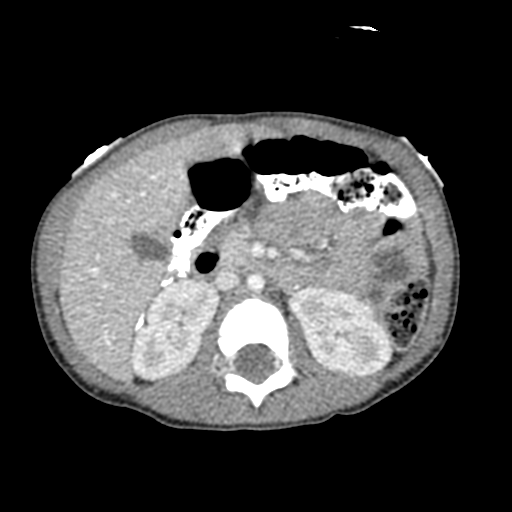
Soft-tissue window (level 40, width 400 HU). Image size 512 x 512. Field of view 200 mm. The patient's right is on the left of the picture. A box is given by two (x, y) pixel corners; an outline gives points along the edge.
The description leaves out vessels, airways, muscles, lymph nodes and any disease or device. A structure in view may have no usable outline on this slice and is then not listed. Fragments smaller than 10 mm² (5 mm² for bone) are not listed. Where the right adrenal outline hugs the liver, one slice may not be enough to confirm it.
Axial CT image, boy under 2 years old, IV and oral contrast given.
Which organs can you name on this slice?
Liver, gallbladder, right kidney, large intestine, duodenum, pancreas, small intestine, spinal canal and left kidney.
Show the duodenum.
Outline (225, 218) (230, 218) (233, 222) (233, 226) (232, 228) (225, 230) (217, 240) (217, 249) (222, 256) (221, 267) (218, 273) (211, 278) (195, 278) (192, 273) (192, 251) (199, 246) (212, 230); 2.0 cm².
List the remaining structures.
Liver: outline (228, 123) (254, 123) (279, 130) (283, 135) (246, 133) (226, 153) (189, 160) (184, 168) (188, 200) (166, 237) (160, 239) (140, 228) (130, 234) (132, 252) (143, 260) (162, 262) (164, 270) (156, 293) (139, 311) (131, 326) (128, 356) (132, 377) (128, 381) (119, 381) (96, 367) (78, 349) (66, 326) (59, 294) (59, 274) (75, 210) (86, 191) (104, 173) (168, 140) (200, 128); 30.8 cm²
Gallbladder: (131, 231)-(168, 260); 1.2 cm²
Right kidney: outline (182, 280) (212, 284) (218, 292) (215, 310) (201, 334) (192, 359) (184, 368) (158, 379) (145, 379) (133, 370) (134, 340) (140, 328) (149, 324) (147, 313) (153, 299) (167, 287); 8.9 cm²
Large intestine: (134, 311)-(145, 332); outline (295, 132) (321, 139) (331, 138) (363, 148) (373, 159) (387, 159) (415, 199) (413, 215) (401, 218) (376, 210) (368, 211) (364, 207) (353, 207) (344, 212) (328, 195) (309, 187) (289, 192) (283, 200) (272, 202) (258, 179) (251, 201) (222, 218) (191, 250) (189, 274) (161, 287) (160, 280) (171, 250) (169, 234) (192, 204) (186, 177) (189, 164) (227, 155) (237, 156) (249, 138) (287, 138); outline (418, 276) (425, 276) (429, 283) (427, 308) (417, 337) (409, 346) (399, 351) (394, 348) (388, 332) (380, 319) (380, 311) (384, 301) (395, 288) (407, 280); 26.7 cm²
Pancreas: (220, 232)-(251, 254)
Small intestine: outline (258, 187) (264, 199) (272, 205) (285, 202) (293, 194) (310, 191) (329, 200) (342, 215) (362, 210) (401, 221) (409, 221) (417, 215) (427, 244) (430, 272) (411, 275) (393, 286) (381, 301) (375, 318) (372, 306) (350, 291) (307, 284) (287, 293) (266, 275) (237, 265) (232, 267) (232, 271) (225, 270) (225, 255) (259, 260) (264, 256) (269, 261) (287, 256) (307, 264) (315, 264) (324, 258) (302, 247) (281, 247) (269, 243) (236, 225) (238, 215) (254, 204); 21.2 cm²
Spinal canal: (234, 345)-(275, 382)
Left kidney: outline (308, 287) (348, 294) (367, 307) (370, 318) (380, 325) (390, 347) (389, 359) (381, 368) (366, 375) (344, 374) (327, 369) (315, 358) (304, 329) (289, 306) (290, 298); 9.4 cm²
Bones: outline (251, 298) (257, 298) (274, 306) (280, 313) (287, 331) (287, 358) (295, 374) (284, 386) (268, 392) (257, 406) (245, 393) (230, 391) (226, 387) (226, 374) (238, 375) (258, 385) (281, 367) (282, 360) (262, 342) (246, 343) (230, 358) (223, 353) (218, 343) (219, 329) (227, 313) (235, 305)
Skin surface: outline (261, 111) (317, 114) (379, 128) (409, 142) (431, 164) (451, 213) (460, 265) (456, 312) (444, 345) (419, 375) (374, 405) (355, 413) (290, 428) (239, 431) (186, 429) (93, 397) (80, 388) (54, 359) (36, 316) (30, 273) (31, 250) (38, 222) (47, 204) (89, 155) (144, 126) (190, 113)